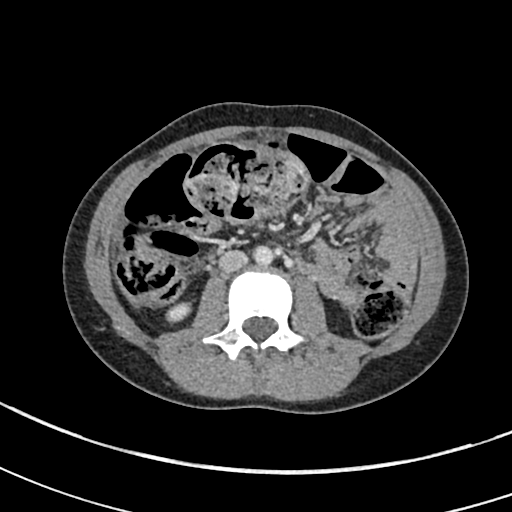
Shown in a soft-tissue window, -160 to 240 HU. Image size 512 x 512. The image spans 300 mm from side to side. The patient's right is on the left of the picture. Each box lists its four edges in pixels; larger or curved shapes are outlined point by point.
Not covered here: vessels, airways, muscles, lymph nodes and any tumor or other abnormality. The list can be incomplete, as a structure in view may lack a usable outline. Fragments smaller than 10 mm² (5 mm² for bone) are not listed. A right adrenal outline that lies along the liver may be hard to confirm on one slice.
Transverse CT slice, female, 10 years old, contrast given.
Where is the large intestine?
Outline (270, 131) (305, 134) (345, 148) (379, 169) (387, 183) (372, 195) (341, 195) (313, 182) (298, 201) (281, 213) (247, 225) (231, 225) (225, 221) (217, 231) (196, 237) (201, 247) (204, 271) (176, 301) (154, 308) (139, 308) (129, 303) (114, 281) (112, 267) (119, 215) (131, 188) (174, 152) (195, 152) (213, 142) (243, 139); outline (362, 268) (377, 270) (406, 299) (410, 306) (408, 316) (393, 332) (373, 341) (366, 341) (358, 337) (353, 331) (350, 320) (359, 291) (349, 282) (349, 279) (354, 272).
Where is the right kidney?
At left=164, top=301, right=193, bottom=323.
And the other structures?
- Small intestine: outline (318, 236) (323, 238) (328, 247) (335, 250) (354, 242) (361, 249) (362, 258) (351, 265) (345, 278) (345, 282) (356, 291) (356, 296) (347, 310) (336, 299) (325, 297) (317, 284) (304, 275) (297, 267) (297, 256) (306, 261) (312, 259) (310, 245); outline (386, 188) (390, 189) (406, 210) (418, 242) (418, 266) (410, 301) (383, 275) (390, 263) (375, 255) (380, 237) (378, 225) (362, 227) (345, 235) (341, 233) (345, 225) (366, 209) (370, 202) (353, 205) (327, 203) (318, 216) (313, 219) (307, 218) (319, 194) (371, 197)
- Skeleton: outline (246, 272) (277, 275) (287, 283) (291, 292) (287, 326) (294, 334) (300, 336) (301, 340) (285, 350) (272, 345) (262, 348) (261, 344) (278, 330) (279, 325) (272, 317) (253, 315) (242, 322) (241, 329) (257, 347) (246, 345) (239, 350) (234, 359) (231, 359) (217, 343) (203, 340) (219, 334) (227, 327) (230, 288) (234, 280)
- Outer skin contour: outline (223, 102) (304, 104) (349, 116) (404, 156) (428, 180) (450, 210) (467, 254) (467, 299) (446, 348) (426, 371) (409, 384) (371, 403) (331, 413) (290, 413) (255, 407) (201, 409) (156, 397) (127, 382) (103, 363) (81, 336) (66, 302) (62, 277) (66, 235) (81, 200) (113, 163) (152, 134) (192, 110)